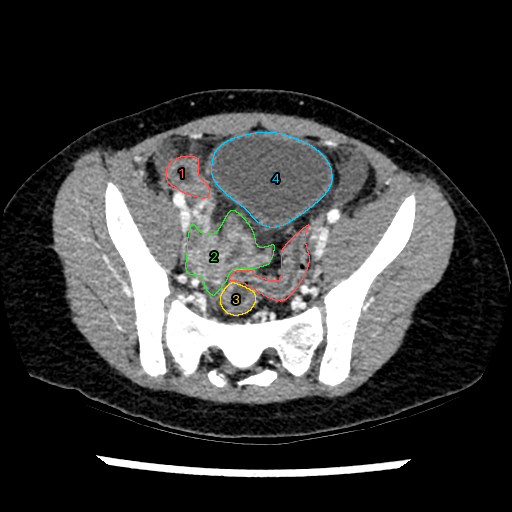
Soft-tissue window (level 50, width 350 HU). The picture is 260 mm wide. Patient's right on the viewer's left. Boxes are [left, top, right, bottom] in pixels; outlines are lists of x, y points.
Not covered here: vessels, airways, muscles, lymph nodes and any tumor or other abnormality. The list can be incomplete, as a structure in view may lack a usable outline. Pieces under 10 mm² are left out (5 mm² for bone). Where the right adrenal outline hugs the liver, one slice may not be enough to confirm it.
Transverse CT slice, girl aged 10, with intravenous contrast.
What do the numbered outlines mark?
1: large bowel
2: small bowel
3: rectum
4: bladder
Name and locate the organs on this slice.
- Small bowel: outline 230,210 235,210 246,220 258,246 274,245 273,255 266,265 233,269 221,288 212,295 206,290 199,275 186,272 188,232 192,223 203,233 215,232
- Large bowel: outline 180,156 194,156 198,159 198,174 206,182 209,189 209,194 207,197 202,198 184,193 172,186 167,181 166,168 168,164; outline 308,224 305,233 305,243 309,255 308,266 297,287 286,299 280,301 272,299 240,281 229,280 230,275 236,270 252,270 262,278 278,280 281,275 282,248 296,233
- Bladder: outline 255,132 276,132 301,140 318,150 331,168 332,180 325,194 303,213 276,227 257,222 216,184 211,174 212,158 221,144
- Rectum: outline 231,282 245,286 252,290 255,294 255,302 253,306 250,310 245,313 238,315 227,313 220,304 220,295 224,288
- Bone: outline 109,183 121,194 146,247 165,271 168,280 170,292 163,301 164,320 161,327 165,371 155,376 145,371 140,360 129,272 107,229 105,192; outline 175,300 198,316 225,325 284,320 316,307 321,316 322,338 313,350 308,367 299,375 283,365 274,347 264,348 253,363 240,367 233,364 216,345 209,345 199,355 195,369 186,374 166,341 167,315; [208, 371, 224, 387]; [239, 370, 276, 386]; outline 411,195 415,200 415,211 410,236 401,251 374,278 368,288 356,323 347,376 335,385 326,384 319,379 327,346 324,298 369,257 399,207
- Body surface (skin): outline 229,88 295,91 342,106 420,151 472,203 510,265 510,299 489,358 470,386 409,411 337,431 276,439 217,439 168,429 127,415 72,391 49,385 32,374 20,353 1,300 1,213 14,193 51,157 102,124 186,94